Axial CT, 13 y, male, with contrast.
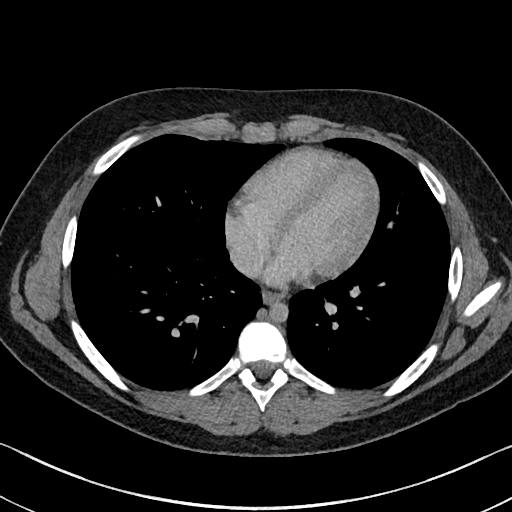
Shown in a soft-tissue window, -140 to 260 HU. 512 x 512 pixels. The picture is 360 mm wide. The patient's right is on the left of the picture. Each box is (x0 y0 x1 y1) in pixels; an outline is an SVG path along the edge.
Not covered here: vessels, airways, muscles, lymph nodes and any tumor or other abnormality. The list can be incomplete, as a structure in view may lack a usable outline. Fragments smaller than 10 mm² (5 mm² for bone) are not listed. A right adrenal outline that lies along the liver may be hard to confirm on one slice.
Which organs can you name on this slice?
Right lung, heart, spinal canal, esophagus and left lung.
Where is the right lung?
Outline M166 134L188 136L204 142L271 145L273 154L231 195L223 215L224 247L228 259L240 274L259 287L261 304L241 328L227 361L214 373L185 387L155 389L123 375L88 336L76 312L72 293V259L82 207L100 177L133 148Z with a hole M155 195L162 201L160 208L155 204Z with a hole M143 307L152 310L148 314H140L138 310Z with a hole M190 313L200 317L198 332H195L194 325L183 324L179 329L180 336L173 338L170 330Z with a hole M157 315L166 319L158 322L155 319Z; about 177.7 cm² on this slice.
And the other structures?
- Heart: outline M301 145L329 148L362 163L377 185L379 208L365 247L345 271L317 285L286 291L262 285L234 265L226 244V211L232 198L260 168L277 155Z; about 85.1 cm² on this slice
- Spinal canal: (253 360 273 378)
- Esophagus: (262 290 285 304); about 1.2 cm² on this slice
- Left lung: outline M337 138L378 144L405 159L421 175L433 195L449 237L447 289L430 337L402 371L370 387H347L319 377L296 358L288 340L292 297L305 290L315 291L350 269L369 244L380 215L382 198L376 174L358 156L328 144Z with a hole M400 196V212L396 215L395 206Z with a hole M391 219L397 223L392 230H387L385 225Z with a hole M384 280L386 284L383 287L374 285Z with a hole M356 283L362 293L350 298L347 291Z with a hole M323 295L337 305L335 316L329 317L325 313Z with a hole M331 319L340 324L335 331L331 328Z; about 109.2 cm² on this slice
- Skeleton: (62 218 76 266); outline M72 322L76 323L83 331L96 350L115 372L120 381L125 386V389L114 384L90 361L76 339L72 328Z; outline M132 137H137V139L132 142L107 168L100 172H94L96 164L104 154L114 146Z; outline M236 358L239 360V367L216 387L199 395H192L190 393L196 386L217 374L230 360H234Z; (239 323 285 362); outline M246 368L251 372L254 378V381L251 385L258 390L266 391L274 384L271 380L278 369H280L287 377L285 382L275 390L265 403L263 410L260 408L256 399L239 376L241 372Z; outline M287 359L290 361L295 360L307 372L331 387L333 389V392L328 393L322 391L293 375L284 366V362Z; outline M432 346H435L436 350L432 360L427 367L409 385L402 390L391 395H386L385 394L398 378L426 350Z; outline M420 164L424 165L441 184L445 195V200L443 202L439 201L433 193L422 174L419 166Z; (448 248 462 298); outline M498 282L499 287L494 294L471 314L467 315L465 313V310L475 297L486 288Z
- Outer skin contour: outline M178 87L373 90L415 102L450 124L477 151L511 199V374L486 391L434 417L363 445L309 455L243 457L181 449L135 433L79 405L27 369L0 342L1 222L44 157L79 120L123 96Z